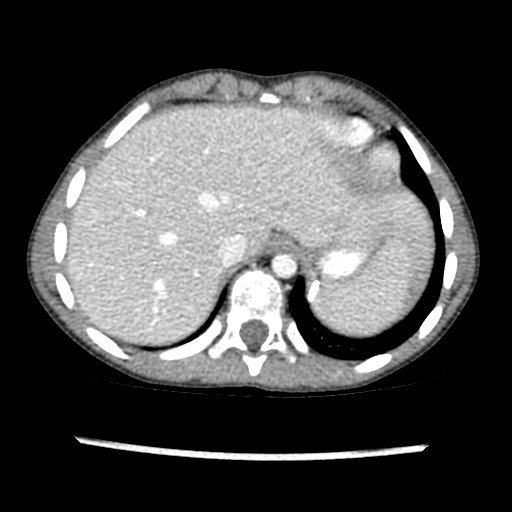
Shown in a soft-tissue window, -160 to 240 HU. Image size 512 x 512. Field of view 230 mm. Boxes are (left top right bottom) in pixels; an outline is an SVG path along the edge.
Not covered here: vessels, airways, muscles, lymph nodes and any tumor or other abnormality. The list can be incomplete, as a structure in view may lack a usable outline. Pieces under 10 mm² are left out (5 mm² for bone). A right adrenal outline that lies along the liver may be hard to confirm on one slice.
Pediatric CT, axial slice, male aged 6, with intravenous and oral contrast.
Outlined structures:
[{"structure": "liver", "location": ["outline M210 106L300 112L307 118L326 158L351 188L366 193L399 188L411 192L422 205L432 230V259L425 284L422 287L417 284L414 243L404 233L316 247L300 242L282 229L273 228L261 250L226 267L211 310L186 336L169 343L138 345L120 341L102 331L81 307L69 272V237L82 192L102 159L136 126L161 114Z"]},
{"structure": "spinal canal", "location": ["(240 321 267 345)"]},
{"structure": "esophagus", "location": ["(268 233 294 251)"]},
{"structure": "left lung", "location": ["outline M394 131L401 135L409 147L437 201L444 248L439 294L418 328L395 347L362 359H340L325 355L307 343L290 313L289 295L299 278L303 280L304 297L315 318L330 331L354 339L376 336L401 321L416 305L430 278L436 250L434 222L428 208L404 179L401 155L393 138Z"]},
{"structure": "spleen", "location": ["outline M394 236H404L409 240L413 257V276L397 317L382 330L367 336H349L330 329L314 313L312 303L315 295L323 289L356 278Z"]},
{"structure": "heart", "location": ["outline M327 107L344 108L364 114L388 132L400 156L399 172L391 183L381 187L363 185L349 177L334 162L321 144L314 126L316 112Z"]},
{"structure": "stomach", "location": ["(315 240 375 283)"]},
{"structure": "bones", "location": ["(54 223 66 262)", "(55 273 74 307)", "(66 169 85 207)", "(87 328 127 358)", "outline M144 103L147 104L148 109L118 140L106 147L104 145L105 141L113 129L132 111Z", "outline M215 320H217L221 325L219 332L205 347L197 353L179 359L168 360L160 357V355L163 352L177 348L202 335Z", "outline M256 270L270 275L278 284L281 295V304L278 309L282 324L279 332L285 344V350L281 351L275 348L262 350L261 347L269 334V327L260 318L253 317L244 321L239 329V336L246 348L243 350L234 346L227 347L214 358L209 351L226 332L234 284L248 272Z", "(243 355 266 375)", "(260 94 278 102)", "(287 322 307 352)", "(355 354 391 372)", "outline M402 127L405 128L415 138L424 151L430 163L429 172H426L418 162L401 130Z", "(419 306 441 338)", "(440 199 453 237)", "(444 252 457 288)"]},
{"structure": "skin surface", "location": ["outline M212 68L259 74L323 71L354 78L394 103L442 158L473 220L479 268L473 289L455 320L418 357L377 381L332 393L157 385L129 377L91 355L72 340L43 308L28 276V242L46 198L70 159L96 130L143 90L179 74Z"]}]